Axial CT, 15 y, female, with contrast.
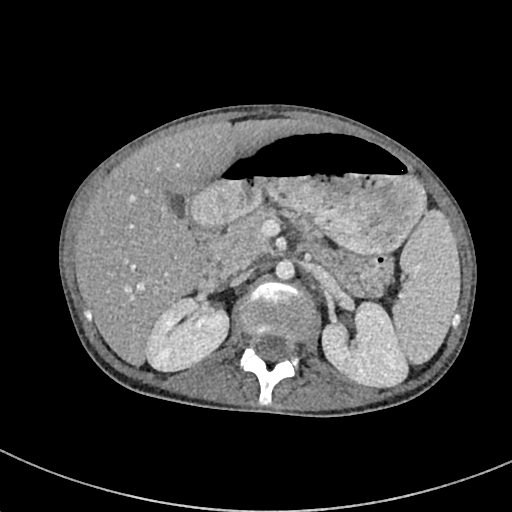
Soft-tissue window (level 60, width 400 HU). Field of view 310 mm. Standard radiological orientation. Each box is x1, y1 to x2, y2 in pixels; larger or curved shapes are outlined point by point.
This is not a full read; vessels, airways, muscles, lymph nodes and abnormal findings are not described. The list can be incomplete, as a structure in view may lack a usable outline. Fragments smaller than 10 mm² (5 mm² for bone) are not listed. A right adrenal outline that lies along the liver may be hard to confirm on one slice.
Anatomy:
Liver: outline [266, 119, 301, 120, 329, 127, 283, 131, 266, 137, 224, 162, 192, 191, 173, 189, 165, 194, 164, 202, 171, 218, 178, 225, 186, 226, 192, 239, 204, 246, 208, 255, 195, 276, 196, 287, 174, 299, 157, 315, 145, 336, 145, 358, 141, 365, 134, 365, 117, 353, 102, 335, 78, 288, 74, 248, 86, 204, 121, 161, 153, 142, 201, 126]; 82.6 cm²
Right kidney: outline [183, 298, 194, 299, 195, 312, 199, 316, 218, 311, 225, 312, 228, 317, 228, 330, 222, 342, 199, 361, 174, 371, 160, 371, 148, 361, 147, 339, 160, 315]; 15.3 cm²
Gallbladder: outline [174, 192, 182, 192, 185, 195, 187, 201, 187, 221, 185, 223, 178, 222, 173, 217, 168, 208, 168, 196]; 1.9 cm²
Stomach: outline [315, 130, 338, 130, 368, 138, 400, 156, 415, 170, 425, 189, 426, 207, 397, 249, 375, 255, 352, 253, 332, 240, 301, 211, 272, 202, 263, 203, 215, 232, 192, 227, 189, 197, 223, 165, 274, 136]; 70.2 cm²
Duodenum: x1=193 y1=231 x2=211 y2=242; outline [207, 262, 211, 262, 214, 264, 219, 272, 219, 281, 213, 292, 210, 294, 200, 291, 198, 288, 198, 278]; x1=296 y1=241 x2=313 y2=252; 3.2 cm²
Pancreas: outline [267, 204, 301, 214, 321, 233, 322, 237, 315, 241, 308, 241, 283, 216, 274, 214, 259, 227, 260, 234, 269, 241, 273, 251, 260, 257, 242, 271, 234, 273, 228, 281, 221, 283, 220, 268, 210, 258, 210, 251, 206, 244, 234, 222]; 12.9 cm²
Spinal canal: outline [266, 339, 273, 339, 281, 342, 283, 346, 283, 355, 279, 359, 270, 362, 265, 360, 260, 355, 259, 346, 262, 341]
Small intestine: outline [323, 240, 332, 249, 344, 251, 359, 258, 391, 256, 394, 261, 394, 275, 387, 291, 375, 298, 356, 297, 351, 294, 330, 271, 312, 256, 316, 243]; 10.1 cm²
Left kidney: outline [366, 301, 375, 302, 385, 310, 407, 362, 406, 376, 399, 384, 391, 387, 371, 387, 350, 379, 337, 369, 324, 353, 321, 341, 324, 328, 331, 323, 341, 324, 347, 330, 351, 342, 356, 336, 356, 310]; 18.2 cm²
Spleen: outline [430, 210, 442, 212, 451, 226, 458, 254, 459, 292, 443, 340, 429, 359, 412, 363, 407, 358, 392, 313, 405, 275, 400, 267, 402, 250]; 27.0 cm²
Bones: x1=85 y1=311 x2=91 y2=321; outline [248, 348, 251, 348, 254, 353, 263, 361, 265, 364, 265, 368, 269, 372, 273, 370, 280, 362, 287, 360, 291, 363, 296, 359, 296, 363, 292, 365, 294, 369, 294, 374, 292, 376, 282, 378, 273, 386, 271, 391, 271, 400, 267, 403, 262, 403, 259, 399, 260, 384, 257, 376, 252, 371, 245, 370, 241, 365, 241, 359, 246, 349]; outline [269, 282, 276, 282, 288, 285, 294, 288, 297, 291, 297, 293, 288, 293, 280, 290, 278, 293, 279, 296, 275, 301, 270, 297, 266, 299, 261, 295, 257, 298, 252, 299, 252, 293, 260, 285]; x1=453 y1=315 x2=459 y2=324
Skin surface: outline [243, 104, 307, 106, 354, 120, 417, 157, 455, 199, 467, 222, 475, 252, 477, 277, 473, 309, 456, 358, 445, 373, 421, 394, 392, 407, 336, 417, 213, 409, 133, 391, 109, 376, 83, 346, 66, 302, 58, 261, 62, 223, 75, 192, 97, 166, 141, 135, 189, 114]